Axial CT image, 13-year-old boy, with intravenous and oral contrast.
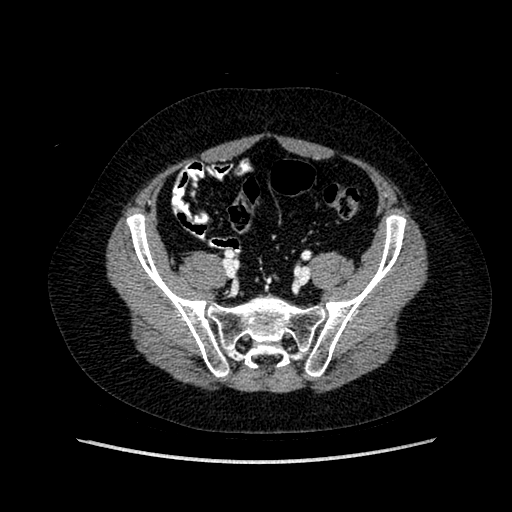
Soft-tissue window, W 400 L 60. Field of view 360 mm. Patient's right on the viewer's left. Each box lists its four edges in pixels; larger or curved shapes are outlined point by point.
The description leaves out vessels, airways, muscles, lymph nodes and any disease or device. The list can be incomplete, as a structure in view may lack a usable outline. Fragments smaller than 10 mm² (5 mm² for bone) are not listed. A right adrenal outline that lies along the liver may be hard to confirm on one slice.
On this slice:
The small bowel is at outline (194, 159) (202, 160) (208, 164) (222, 162) (230, 162) (232, 164) (229, 173) (221, 180) (206, 176) (199, 186) (190, 184) (185, 191) (185, 198) (190, 202) (193, 213) (200, 214) (205, 210) (211, 216) (212, 223) (207, 235) (209, 237) (231, 235) (239, 238) (241, 240) (241, 250) (239, 252) (231, 248) (224, 249) (209, 245) (183, 228) (174, 216) (172, 209) (174, 182) (180, 169); left=234, top=156, right=253, bottom=176. Large bowel: left=226, top=174, right=262, bottom=235; left=268, top=157, right=316, bottom=196; left=322, top=182, right=361, bottom=220. Bone: outline (135, 214) (144, 218) (147, 246) (159, 276) (178, 297) (203, 300) (206, 311) (214, 306) (233, 308) (258, 298) (275, 298) (303, 310) (321, 307) (325, 315) (314, 327) (307, 351) (284, 365) (279, 364) (283, 359) (280, 352) (256, 353) (250, 358) (255, 366) (250, 367) (243, 357) (235, 359) (227, 353) (220, 342) (217, 322) (206, 312) (204, 317) (229, 367) (226, 374) (216, 375) (205, 361) (178, 309) (140, 263) (127, 222) with a hole (246, 333) (254, 340) (254, 346) (242, 355) (234, 346) with a hole (285, 333) (297, 342) (295, 354) (288, 354) (279, 343); outline (391, 216) (400, 216) (405, 220) (401, 246) (395, 261) (359, 303) (355, 312) (346, 322) (331, 357) (322, 372) (319, 375) (311, 375) (306, 369) (306, 364) (328, 319) (326, 304) (353, 299) (371, 281) (382, 259) (386, 241) (386, 220). Body surface (skin) at outline (224, 87) (310, 87) (348, 96) (372, 109) (397, 129) (434, 173) (475, 237) (491, 286) (491, 313) (484, 339) (468, 364) (439, 391) (398, 413) (344, 429) (314, 433) (216, 433) (183, 427) (120, 401) (99, 387) (75, 361) (58, 329) (48, 296) (48, 270) (60, 238) (105, 166) (137, 128) (160, 110) (183, 98).